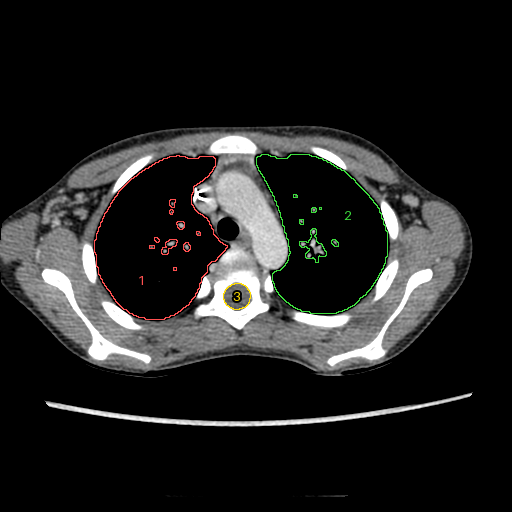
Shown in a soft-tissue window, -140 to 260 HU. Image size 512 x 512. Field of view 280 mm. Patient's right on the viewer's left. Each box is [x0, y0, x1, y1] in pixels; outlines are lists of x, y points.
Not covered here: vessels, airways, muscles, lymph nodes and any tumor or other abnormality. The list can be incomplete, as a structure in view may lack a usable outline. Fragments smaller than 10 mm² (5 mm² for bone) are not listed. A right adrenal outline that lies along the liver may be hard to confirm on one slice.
Transverse CT slice, boy aged 8, with intravenous and oral contrast.
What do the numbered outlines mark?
1: right lung
2: left lung
3: spinal canal
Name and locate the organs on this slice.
[{"structure": "spinal canal", "location": ["[223, 283, 250, 309]"]},
{"structure": "right lung", "location": ["outline 176,155 215,158 215,166 209,175 193,187 191,203 207,218 213,233 227,247 207,266 207,272 188,305 164,319 145,319 123,309 102,282 96,266 94,240 104,213 118,191 145,168 with a hole 170,239 175,239 176,244 163,254 161,250"]},
{"structure": "left lung", "location": ["outline 261,154 277,158 309,154 322,158 344,170 379,208 387,231 387,256 371,288 354,305 336,313 310,313 293,307 276,291 272,273 285,264 290,252 278,207 256,165 256,157 with a hole 313,228 316,241 326,252 324,256 318,256 317,262 313,257 307,258 305,254 309,249 299,244 310,239"]},
{"structure": "esophagus", "location": ["[233, 235, 248, 249]"]},
{"structure": "bones", "location": ["outline 45,269 57,270 68,278 73,291 74,299 81,312 105,339 118,347 145,354 149,356 150,360 146,363 136,357 117,352 110,352 103,359 96,359 91,356 88,352 93,341 91,332 73,309 65,294 57,287 47,283 44,280 42,277 42,272", "[82, 245, 95, 282]", "outline 104,302 109,302 117,306 125,312 138,327 135,329 130,329 120,325 106,312 103,306", "outline 148,156 149,160 147,163 133,174 120,187 114,190 114,186 118,178 132,164", "outline 239,271 250,272 257,278 259,282 260,300 266,304 268,308 265,311 258,313 240,328 233,326 223,318 216,315 197,314 197,308 201,305 208,305 214,297 214,284 219,280 226,279 233,272 with a hole 235,281 245,285 252,295 252,301 246,307 238,311 228,307 223,300 225,288", "[198, 277, 210, 297]", "[210, 136, 255, 153]", "[223, 251, 238, 260]", "[264, 276, 272, 291]", "[297, 313, 345, 327]", "[313, 148, 345, 167]", "outline 423,269 431,270 432,276 428,281 421,283 411,291 400,312 386,328 381,341 381,348 384,350 383,355 376,359 369,359 360,355 353,356 340,360 333,365 330,365 328,363 328,360 331,357 362,348 374,340 402,300 409,278 414,273", "outline 393,261 397,262 396,274 385,293 381,297 376,299 375,297 377,293 378,280 383,271", "outline 383,202 392,210 396,217 398,224 398,234 396,237 392,237 390,235 386,226 381,210 381,205"]},
{"structure": "skin surface", "location": ["outline 274,125 330,127 368,140 415,180 453,205 468,226 471,260 461,285 414,342 390,362 372,369 324,375 281,359 232,356 141,375 115,373 92,367 74,356 1,286 1,221 46,190 89,154 124,138 156,130"]}]